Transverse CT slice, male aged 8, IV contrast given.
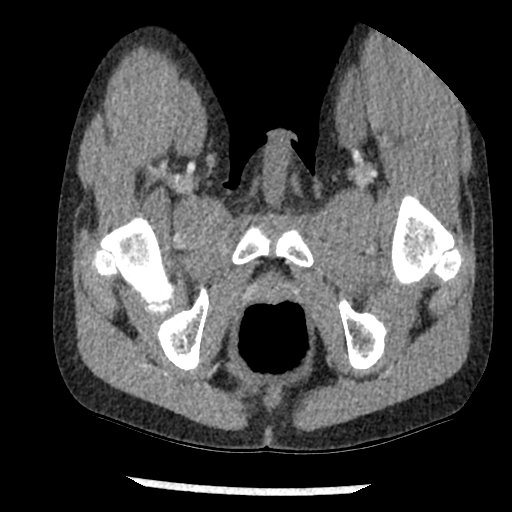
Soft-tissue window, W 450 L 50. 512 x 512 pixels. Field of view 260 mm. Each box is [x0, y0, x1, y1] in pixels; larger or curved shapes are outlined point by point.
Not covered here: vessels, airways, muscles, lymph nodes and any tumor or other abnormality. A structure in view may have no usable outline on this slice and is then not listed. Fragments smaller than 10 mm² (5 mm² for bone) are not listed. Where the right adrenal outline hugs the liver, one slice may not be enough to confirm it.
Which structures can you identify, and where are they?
- Urinary bladder: [263, 269, 283, 283]
- Rectum: outline 281,298 293,298 305,307 311,350 305,362 290,375 280,379 265,379 249,372 240,364 235,349 237,326 240,314 248,303
- Prostate: [256, 283, 291, 298]
- Right proximal femur: outline 136,218 145,220 150,226 159,250 162,270 173,288 165,302 170,308 164,311 152,311 141,293 126,280 119,269 112,274 101,273 95,264 96,253 102,249 100,243 102,239
- Left proximal femur: outline 406,196 421,204 452,236 452,246 459,254 460,263 457,272 451,278 444,279 431,267 421,277 404,282 394,270 392,244 402,201
- Other bones: outline 203,290 207,295 208,307 199,344 199,360 193,368 183,369 173,363 165,354 158,338 158,331 166,320 184,310 189,310; [232, 228, 269, 263]; [276, 230, 313, 266]; [339, 301, 385, 369]
- Outer skin contour: outline 145,28 162,28 173,33 195,56 223,110 231,155 238,165 276,130 288,132 302,154 311,153 328,81 347,38 358,28 374,30 400,45 421,61 455,96 475,126 486,155 493,227 493,324 485,366 467,398 454,412 402,437 374,441 343,451 237,453 181,445 114,423 90,411 72,395 58,366 53,337 56,231 64,166 78,109 98,64 118,41